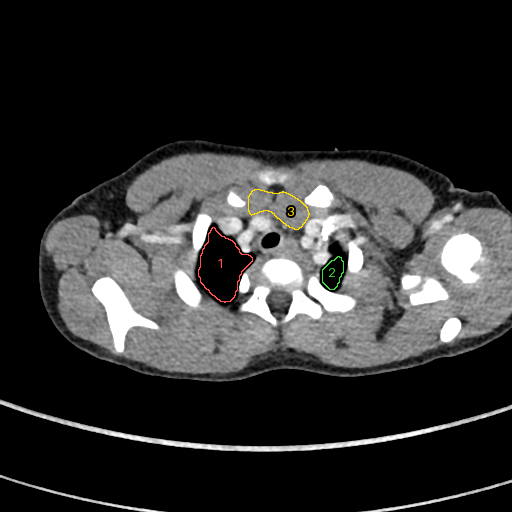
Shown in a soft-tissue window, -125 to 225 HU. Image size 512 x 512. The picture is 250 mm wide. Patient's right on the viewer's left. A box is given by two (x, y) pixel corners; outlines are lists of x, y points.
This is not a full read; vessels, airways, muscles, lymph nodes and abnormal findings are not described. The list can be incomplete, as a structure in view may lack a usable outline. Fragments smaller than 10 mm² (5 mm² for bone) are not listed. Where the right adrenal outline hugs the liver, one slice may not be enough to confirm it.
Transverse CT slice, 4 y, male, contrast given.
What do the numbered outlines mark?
1: right lung
2: left lung
3: thymus
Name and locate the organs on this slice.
Right lung: outline (212, 227) (222, 236) (232, 240) (242, 254) (248, 254) (252, 257) (252, 261) (241, 272) (237, 282) (237, 290) (230, 301) (224, 302) (217, 299) (204, 287) (198, 276) (200, 255) (208, 241) (208, 233)
Thymus: (248, 189)-(309, 229)
Vertebral canal: (266, 287)-(291, 312)
Esophagus: (281, 238)-(297, 255)
Left lung: (322, 256)-(343, 289)
Bone: outline (106, 277) (110, 278) (117, 284) (131, 308) (137, 314) (150, 320) (157, 326) (156, 328) (140, 325) (131, 326) (125, 334) (122, 351) (116, 349) (106, 309) (92, 291) (94, 284) (99, 279); (175, 271)-(200, 306); outline (201, 214) (207, 215) (211, 220) (207, 227) (203, 242) (197, 250) (193, 244) (193, 230) (197, 219); (227, 192)-(241, 206); (240, 274)-(249, 292); outline (258, 286) (266, 287) (269, 290) (265, 297) (265, 302) (270, 314) (275, 320) (274, 324) (256, 313) (242, 309) (243, 305) (253, 295) (254, 290); (263, 259)-(301, 284); outline (295, 290) (299, 290) (306, 297) (319, 306) (321, 310) (321, 314) (319, 317) (313, 318) (306, 313) (296, 313) (293, 317) (286, 320) (286, 316) (288, 314) (293, 299) (292, 293); (305, 185)-(332, 207); outline (312, 277) (315, 277) (320, 285) (329, 292) (345, 295) (351, 298) (354, 301) (353, 306) (346, 311) (327, 310) (322, 303) (311, 295) (308, 291) (308, 283); (321, 223)-(336, 240); (348, 242)-(363, 272); (402, 275)-(420, 289); (410, 279)-(447, 304); (440, 318)-(460, 341); (441, 234)-(482, 283)
Body surface (skin): outline (191, 139) (267, 149) (382, 150) (415, 160) (464, 188) (495, 196) (511, 210) (510, 332) (460, 355) (364, 377) (276, 370) (231, 382) (187, 381) (145, 375) (84, 352) (57, 329) (42, 300) (39, 253) (46, 228) (77, 197) (152, 150) (170, 142)